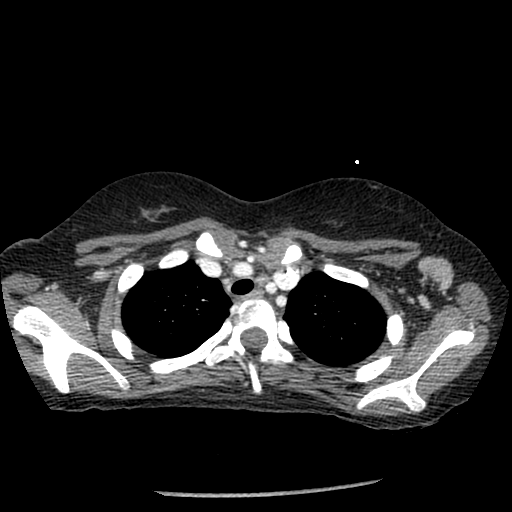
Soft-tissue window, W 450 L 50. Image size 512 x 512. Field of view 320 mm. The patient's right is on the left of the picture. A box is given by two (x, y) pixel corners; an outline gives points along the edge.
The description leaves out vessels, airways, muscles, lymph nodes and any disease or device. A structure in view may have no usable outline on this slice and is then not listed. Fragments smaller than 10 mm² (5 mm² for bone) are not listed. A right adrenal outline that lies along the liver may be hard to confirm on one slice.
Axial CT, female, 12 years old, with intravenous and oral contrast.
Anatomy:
| Structure | Location |
|---|---|
| Right lung | outline (187, 262) (192, 262) (205, 277) (217, 280) (230, 304) (227, 315) (214, 333) (194, 349) (166, 357) (141, 347) (129, 335) (122, 320) (122, 306) (143, 277) |
| Right breast | (134, 202)-(175, 221) |
| Spinal canal | (240, 327)-(269, 353) |
| Esophagus | (240, 287)-(264, 300) |
| Left lung | outline (314, 272) (356, 286) (380, 307) (385, 318) (381, 340) (361, 359) (341, 365) (323, 363) (301, 349) (292, 336) (284, 316) (288, 298) (300, 281) |
| Bones | outline (28, 306) (39, 308) (67, 332) (71, 338) (104, 358) (124, 377) (127, 382) (124, 385) (127, 387) (121, 387) (113, 376) (92, 357) (73, 352) (66, 363) (69, 390) (64, 392) (58, 389) (43, 364) (41, 342) (35, 336) (21, 333) (13, 325) (14, 316) (19, 310); outline (114, 329) (121, 332) (129, 340) (131, 344) (132, 359) (128, 359) (123, 356) (114, 345) (111, 334) (112, 330); (118, 264)-(143, 291); outline (256, 299) (270, 305) (276, 322) (282, 321) (287, 325) (291, 343) (279, 337) (277, 340) (291, 355) (291, 361) (274, 362) (270, 359) (262, 361) (261, 353) (268, 342) (268, 337) (263, 329) (252, 326) (244, 329) (240, 334) (240, 343) (244, 348) (242, 354) (235, 350) (233, 355) (215, 361) (210, 366) (204, 358) (167, 373) (157, 373) (151, 368) (154, 362) (191, 353) (220, 330) (229, 318) (233, 306); (159, 250)-(187, 267); (196, 232)-(222, 257); (249, 364)-(260, 391); (281, 245)-(301, 265); outline (326, 264) (339, 266) (361, 274) (367, 280) (367, 285) (364, 287) (355, 283) (337, 279) (329, 275) (324, 270); outline (385, 356) (392, 357) (389, 365) (381, 373) (367, 381) (358, 381) (355, 379) (357, 371) (362, 366); outline (454, 330) (471, 331) (474, 335) (468, 344) (459, 344) (444, 350) (419, 376) (415, 390) (424, 402) (422, 407) (421, 406) (417, 410) (411, 409) (399, 398) (390, 396) (376, 399) (360, 408) (358, 407) (358, 403) (361, 399) (373, 389) (394, 381) (402, 380) (415, 373) (443, 339); (387, 314)-(403, 344) |
| Skin surface | outline (154, 171) (187, 174) (246, 200) (272, 198) (320, 180) (357, 177) (380, 182) (418, 201) (480, 250) (508, 293) (495, 344) (470, 393) (434, 423) (393, 430) (371, 429) (316, 413) (207, 407) (66, 411) (52, 406) (34, 383) (14, 339) (1, 298) (1, 250) (20, 240) (48, 232) (108, 184) (133, 174) |